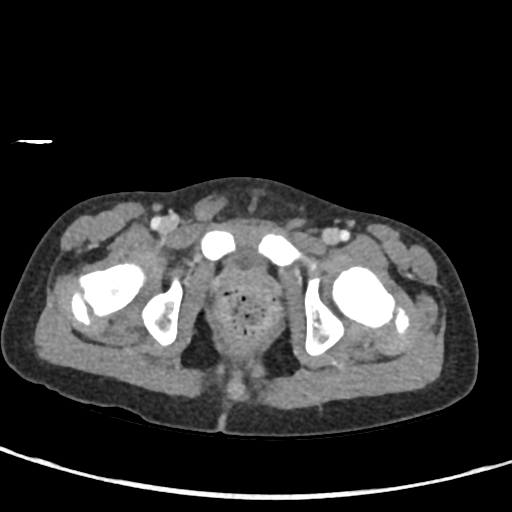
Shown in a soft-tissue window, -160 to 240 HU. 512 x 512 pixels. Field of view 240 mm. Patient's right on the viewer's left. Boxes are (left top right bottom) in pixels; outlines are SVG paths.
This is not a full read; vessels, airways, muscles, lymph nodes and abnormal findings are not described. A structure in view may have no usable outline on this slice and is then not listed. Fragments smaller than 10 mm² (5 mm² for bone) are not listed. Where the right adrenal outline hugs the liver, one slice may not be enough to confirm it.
CT, axial slice, boy aged 4, contrast given.
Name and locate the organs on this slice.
| Structure | Location |
|---|---|
| Right proximal femur | (72 293 89 324); outline M121 264H134L138 266L144 273V282L124 306L110 313L97 315L94 313L92 306L84 298V288L79 280L86 274L100 272Z |
| Rectum | outline M244 283L257 284L271 291L280 302L282 315L275 327L253 350L245 355L236 356L229 350L220 332L214 315L213 300L220 290L234 284Z |
| Urinary bladder | outline M240 248H250L261 254L266 262L265 268L252 273H241L229 267L226 262L228 257Z |
| Prostate | (233 274 257 282) |
| Left proximal femur | outline M356 267L370 270L393 299L391 318L379 326L365 325L348 316L338 307L333 298V287L337 278L344 271Z; (395 308 408 332) |
| Other bones | outline M175 280L179 283L182 291L177 316L176 336L171 343L162 345L146 327L142 312L151 299L168 291Z; outline M211 231H224L229 233L233 237L234 243V248L231 251L223 254L214 260L206 257L202 251V240L205 235Z; outline M268 234L279 235L283 237L297 250L299 256L290 263L285 265H279L275 263L270 258L259 251V245L262 239Z; outline M315 278L319 280L317 291L320 301L341 322L343 333L336 342L323 352L317 355H312L308 353L305 348L307 333L305 296L310 280Z |
| Skin surface | outline M226 177H254L280 182L348 208L399 221L434 241L457 272L475 325L478 364L469 392L437 415L386 429L318 439H238L169 431L122 411L72 403L24 379L1 361V313L10 301L35 247L63 213L84 200L103 194L171 190Z |